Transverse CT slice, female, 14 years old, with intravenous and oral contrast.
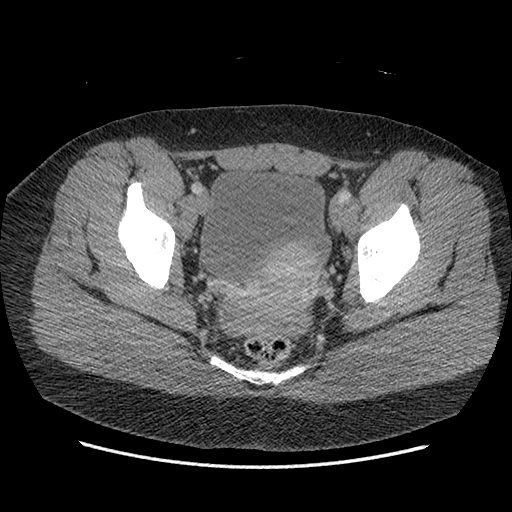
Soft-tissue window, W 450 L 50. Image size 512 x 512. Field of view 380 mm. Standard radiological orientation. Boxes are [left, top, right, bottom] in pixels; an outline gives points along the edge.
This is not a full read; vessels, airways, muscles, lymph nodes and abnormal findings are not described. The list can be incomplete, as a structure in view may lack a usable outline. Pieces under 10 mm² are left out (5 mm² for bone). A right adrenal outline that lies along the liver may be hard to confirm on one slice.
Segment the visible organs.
[{"structure": "bladder", "location": ["outline 224,171 294,175 319,184 324,191 323,217 329,239 328,257 301,241 285,241 266,251 257,274 245,283 221,280 207,273 201,263 202,231 212,201 214,181"]},
{"structure": "rectum", "location": ["[244, 334, 290, 365]"]},
{"structure": "uterus with cervix", "location": ["outline 287,244 308,246 322,260 306,327 290,335 274,332 239,335 224,329 219,323 223,285 252,280 272,251"]},
{"structure": "bone", "location": ["outline 135,182 141,185 146,207 169,224 175,237 168,278 161,288 149,285 139,276 126,256 118,237 118,228 126,208 128,187", "outline 214,356 236,369 244,371 280,374 296,367 299,367 302,370 296,375 292,375 278,383 272,381 262,381 259,378 254,378 251,380 241,379 228,371 212,364 211,360", "outline 403,204 409,211 419,237 417,259 378,301 367,301 360,293 358,242 368,230 389,219"]},
{"structure": "body surface (skin)", "location": ["outline 266,104 299,104 372,114 417,126 451,142 496,174 510,218 510,293 493,350 461,407 446,419 376,443 333,451 273,453 197,449 143,439 103,427 51,403 40,392 24,363 1,293 1,219 12,189 67,142 109,122 155,110"]}]